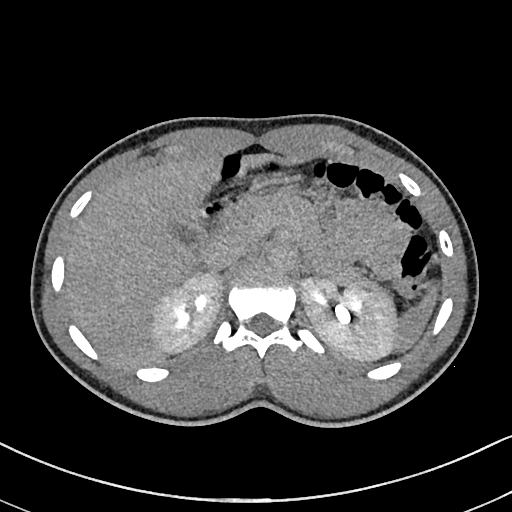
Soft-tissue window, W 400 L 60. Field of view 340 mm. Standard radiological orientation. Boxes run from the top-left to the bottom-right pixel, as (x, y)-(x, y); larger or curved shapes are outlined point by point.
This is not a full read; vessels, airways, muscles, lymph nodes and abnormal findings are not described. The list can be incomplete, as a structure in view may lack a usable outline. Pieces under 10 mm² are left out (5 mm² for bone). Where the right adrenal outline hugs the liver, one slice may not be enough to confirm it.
CT, axial slice, male aged 15, contrast given.
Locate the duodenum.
Outline (234, 191) (246, 191) (251, 193) (253, 196) (236, 203) (223, 214) (219, 221) (219, 239) (207, 246) (204, 251) (205, 260) (210, 270) (200, 271) (200, 262) (192, 251) (192, 248) (197, 246) (201, 240) (198, 224) (198, 213) (206, 204).
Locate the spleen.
Outline (435, 280) (438, 283) (437, 297) (432, 313) (423, 332) (409, 349) (402, 353) (396, 354) (394, 352) (394, 348) (399, 336) (399, 317) (421, 301) (429, 285).
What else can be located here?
Liver: outline (204, 158) (215, 158) (218, 166) (196, 214) (190, 219) (169, 223) (166, 230) (174, 243) (193, 254) (198, 270) (163, 293) (153, 303) (148, 315) (149, 341) (165, 358) (136, 369) (114, 367) (98, 355) (77, 324) (69, 304) (66, 262) (74, 230) (92, 200) (118, 180) (153, 166); outline (262, 154) (284, 158) (294, 158) (302, 161) (283, 164) (274, 159) (269, 159) (244, 171) (241, 170) (242, 158) (244, 156)
Right kidney: outline (204, 272) (213, 272) (222, 281) (221, 301) (215, 320) (207, 334) (196, 345) (179, 353) (166, 353) (152, 341) (150, 334) (152, 311) (157, 302) (170, 290)
Gallbladder: (168, 224)-(198, 247)
Large intestine: (216, 152)-(242, 180); (267, 161)-(280, 171); outline (318, 162) (346, 162) (372, 169) (390, 180) (418, 208) (433, 248) (433, 256) (426, 279) (413, 298) (402, 296) (393, 285) (396, 267) (407, 239) (406, 228) (379, 198) (363, 198) (352, 186) (339, 189) (326, 179) (313, 175) (311, 167)
Pancreas: outline (274, 195) (305, 199) (330, 251) (340, 261) (387, 291) (394, 300) (356, 285) (341, 286) (334, 279) (315, 272) (303, 250) (283, 224) (273, 226) (249, 246) (235, 245) (224, 239) (221, 222) (232, 208) (253, 198)
Spinal canal: (250, 314)-(273, 334)
Left kidney: outline (308, 277) (331, 280) (340, 293) (345, 287) (352, 286) (385, 297) (393, 306) (397, 323) (391, 350) (380, 358) (362, 362) (348, 359) (330, 348) (313, 327) (304, 308) (300, 284)
Small intestine: outline (315, 179) (328, 183) (343, 199) (380, 201) (404, 228) (405, 241) (389, 279) (376, 279) (374, 272) (366, 265) (359, 261) (347, 263) (330, 248) (312, 205) (310, 186)
Bones: (52, 257)-(63, 289); outline (86, 192) (89, 192) (91, 194) (88, 201) (77, 215) (72, 216) (70, 213) (72, 207); outline (71, 326) (76, 327) (87, 340) (96, 354) (95, 358) (92, 358) (87, 355) (77, 346) (70, 335); (137, 368)-(167, 381); outline (224, 322) (229, 325) (231, 335) (233, 335) (239, 327) (242, 326) (262, 338) (285, 327) (290, 335) (295, 340) (298, 340) (300, 338) (298, 333) (301, 330) (307, 330) (318, 341) (323, 348) (323, 351) (320, 353) (316, 352) (304, 343) (294, 350) (284, 344) (272, 343) (268, 346) (262, 356) (249, 343) (228, 350) (221, 343) (216, 343) (214, 341) (218, 329); (229, 287)-(295, 323); (368, 362)-(399, 379); outline (402, 174) (410, 178) (418, 186) (419, 193) (417, 195) (414, 195) (405, 187) (400, 178); outline (447, 299) (451, 301) (451, 311) (440, 330) (434, 332) (436, 318) (442, 304); (440, 231)-(452, 255)
Skin surface: outline (292, 114) (329, 114) (374, 127) (415, 153) (445, 185) (471, 234) (479, 273) (475, 317) (459, 352) (431, 384) (402, 406) (370, 421) (344, 427) (308, 425) (261, 407) (216, 423) (172, 425) (129, 413) (91, 392) (47, 349) (36, 328) (30, 303) (36, 245) (44, 221) (59, 194) (97, 154) (148, 126) (192, 116) (266, 119)